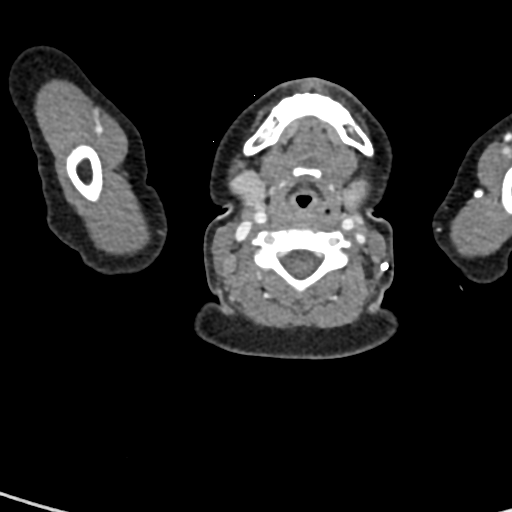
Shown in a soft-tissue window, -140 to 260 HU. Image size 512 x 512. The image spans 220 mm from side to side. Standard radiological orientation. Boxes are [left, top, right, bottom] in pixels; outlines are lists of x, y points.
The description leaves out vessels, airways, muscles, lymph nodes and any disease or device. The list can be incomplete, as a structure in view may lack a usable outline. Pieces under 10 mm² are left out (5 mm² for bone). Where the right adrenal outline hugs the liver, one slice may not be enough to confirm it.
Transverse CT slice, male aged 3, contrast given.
Anatomy:
| Organ or tissue | Where |
|---|---|
| Spinal canal | [283, 251, 318, 279] |
| Esophagus | [291, 210, 316, 223] |
| Bones | [66, 145, 102, 200]; outline 298,93 316,93 340,104 369,140 373,151 371,155 366,155 356,147 344,143 332,125 314,115 305,115 292,120 282,130 275,143 250,155 245,154 245,143 259,129 272,109 284,98; outline 291,229 310,230 314,233 338,231 350,244 348,247 339,249 346,256 346,263 339,268 326,272 302,290 294,287 272,268 259,266 254,257 262,247 252,242 258,234 262,231 271,233 with a hole 296,248 309,249 318,254 322,253 325,257 321,265 304,280 294,279 282,267 276,257 278,252 284,253; [293, 167, 320, 177]; [502, 168, 511, 213] |
| Skin surface | outline 37,46 55,48 71,58 129,119 140,136 149,177 165,211 167,230 159,254 138,271 109,274 92,268 56,236 48,223 32,146 8,86 15,60 24,51; outline 301,78 326,80 350,92 382,126 391,149 391,170 382,210 393,241 393,274 387,295 392,328 375,347 335,359 294,360 234,353 207,341 198,328 198,318 207,297 203,244 213,214 210,173 218,144 234,119 253,101 280,84; outline 509,116 510,270 490,281 472,281 459,274 441,251 434,237 433,219 470,147 494,124 |